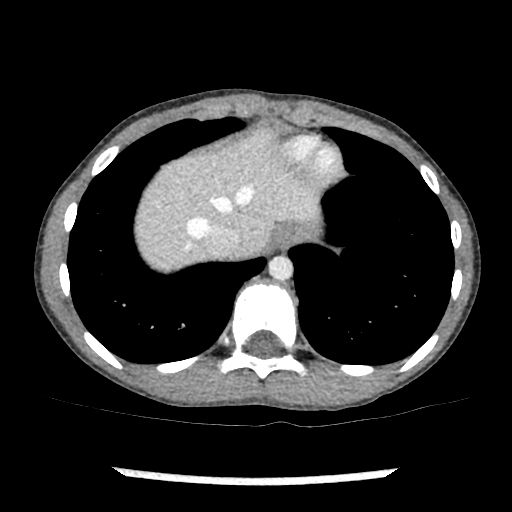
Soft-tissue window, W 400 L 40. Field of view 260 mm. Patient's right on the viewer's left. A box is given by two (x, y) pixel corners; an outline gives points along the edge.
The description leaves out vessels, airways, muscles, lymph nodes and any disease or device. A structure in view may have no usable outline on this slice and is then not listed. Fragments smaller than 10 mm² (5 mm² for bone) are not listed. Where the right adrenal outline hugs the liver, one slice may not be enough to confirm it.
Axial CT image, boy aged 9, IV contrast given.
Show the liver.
Outline (261, 129) (272, 133) (268, 148) (276, 162) (317, 194) (319, 222) (312, 224) (302, 219) (279, 219) (269, 230) (261, 250) (240, 255) (236, 252) (240, 244) (236, 230) (196, 217) (186, 223) (185, 229) (191, 236) (204, 241) (211, 257) (171, 270) (152, 265) (138, 245) (135, 224) (142, 196) (154, 177) (171, 162) (225, 148).
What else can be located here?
- Spinal canal: outline (261, 330) (271, 332) (279, 340) (279, 349) (277, 353) (271, 357) (258, 357) (254, 355) (248, 348) (248, 340) (251, 335)
- Right lung: outline (223, 118) (237, 119) (242, 126) (164, 161) (150, 175) (135, 203) (131, 239) (143, 265) (164, 277) (212, 262) (230, 264) (261, 258) (264, 260) (263, 268) (237, 289) (225, 326) (206, 349) (174, 361) (140, 363) (125, 359) (89, 331) (72, 299) (68, 248) (80, 201) (90, 183) (137, 140) (181, 120) (206, 122)
- Left lung: outline (327, 128) (360, 134) (398, 152) (437, 197) (449, 223) (453, 274) (443, 314) (431, 334) (414, 351) (388, 363) (342, 363) (331, 359) (312, 346) (300, 324) (300, 298) (296, 292) (290, 250) (312, 244) (332, 252) (341, 260) (342, 253) (353, 244) (352, 241) (335, 243) (330, 235) (330, 221) (324, 203) (337, 186) (355, 174) (346, 168) (342, 148) (325, 131)
- Heart: outline (293, 131) (321, 134) (335, 143) (340, 151) (342, 162) (341, 173) (335, 182) (321, 189) (312, 188) (293, 176) (279, 163) (272, 153) (270, 143) (281, 134)
- Esophagus: outline (287, 220) (297, 220) (302, 222) (304, 231) (302, 234) (289, 238) (282, 246) (275, 247) (271, 243) (272, 230) (280, 222)
- Skeleton: (60, 265)-(69, 293); (64, 204)-(76, 229); outline (87, 333) (99, 342) (116, 359) (119, 363) (118, 367) (106, 361) (89, 346) (84, 337); (92, 147)-(117, 173); (159, 358)-(193, 373); outline (256, 284) (277, 286) (287, 293) (293, 307) (295, 337) (293, 342) (287, 345) (271, 330) (258, 329) (244, 340) (239, 349) (244, 354) (263, 360) (290, 356) (302, 366) (302, 372) (292, 369) (274, 369) (261, 377) (249, 367) (222, 370) (223, 362) (232, 356) (237, 347) (232, 329) (236, 303) (246, 288); (343, 365)-(371, 375); outline (434, 336) (437, 339) (429, 352) (417, 363) (408, 369) (404, 370) (402, 368) (405, 363) (430, 338); (421, 166)-(439, 191); (451, 222)-(461, 246); (452, 271)-(461, 297)
- Outer skin contour: outline (219, 89) (316, 96) (376, 114) (409, 135) (453, 185) (475, 227) (480, 256) (479, 281) (459, 332) (444, 353) (419, 376) (369, 403) (336, 411) (294, 411) (259, 405) (178, 407) (144, 397) (102, 375) (84, 362) (51, 324) (36, 292) (34, 259) (44, 215) (58, 189) (92, 149) (126, 118) (161, 102)